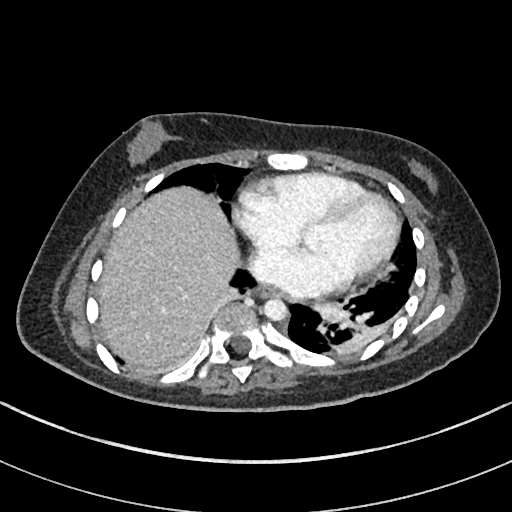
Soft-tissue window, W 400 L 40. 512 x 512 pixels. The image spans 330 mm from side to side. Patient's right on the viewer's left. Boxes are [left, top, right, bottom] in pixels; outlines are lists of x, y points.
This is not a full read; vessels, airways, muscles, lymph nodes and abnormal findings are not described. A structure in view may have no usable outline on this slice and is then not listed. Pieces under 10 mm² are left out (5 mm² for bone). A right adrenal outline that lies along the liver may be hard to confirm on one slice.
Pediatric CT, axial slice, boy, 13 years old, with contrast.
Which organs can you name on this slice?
Spinal canal, right lung, left lung, heart, esophagus and liver.
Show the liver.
Outline 181,187 197,190 217,204 233,234 238,262 225,280 225,292 209,322 190,349 179,359 164,365 140,365 118,355 104,333 99,294 105,257 112,237 133,210 156,194.
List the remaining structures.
Spinal canal: [233, 337, 251, 354]
Right lung: outline 205,164 222,164 225,166 238,168 242,171 241,178 229,198 224,199 221,197 217,184 213,189 202,189 188,183 179,183 166,187 161,186 162,183 174,173 191,166 202,166
Left lung: outline 294,304 306,306 319,315 321,321 318,328 323,334 329,333 332,336 339,331 347,331 349,333 349,337 339,343 332,344 327,350 321,352 311,351 299,345 293,341 288,334 288,324 291,316 290,307; outline 404,227 408,227 411,231 416,256 415,271 407,291 407,299 392,316 380,323 370,324 368,321 372,313 370,311 354,311 355,304 352,300 379,283 386,281 396,270 394,253
Heart: outline 304,169 338,171 368,180 391,198 401,214 397,241 382,269 349,291 322,298 298,297 261,277 233,215 234,198 241,185 252,176
Esophagus: [260, 285, 282, 297]
Skeleton: [86, 298, 98, 322]; [91, 260, 102, 280]; outline 98,344 102,345 112,357 116,364 118,370 117,372 112,371 102,361 97,352; [112, 208, 125, 227]; [145, 174, 163, 191]; outline 207,338 209,338 209,341 207,343 207,354 195,366 192,374 188,378 174,382 163,382 161,380 165,375 183,365 197,351 201,341; [200, 367, 205, 376]; [210, 328, 229, 363]; [233, 366, 251, 381]; outline 253,329 256,329 260,333 263,337 263,343 271,351 277,352 284,356 291,362 291,365 278,365 265,355 261,355 255,359 251,358 249,356 249,352 252,348 252,343 250,339 243,333 247,330; outline 268,324 270,324 277,332 296,345 309,352 324,355 332,360 333,363 328,365 315,366 296,361 293,358 289,349 277,345 267,339 266,334 262,330 262,326 266,327; [268, 154, 306, 169]; [361, 340, 383, 359]; [388, 183, 404, 202]; [393, 317, 407, 337]; [405, 296, 418, 315]; [413, 228, 424, 248]; outline 439,305 442,305 444,307 443,313 438,318 433,319 414,333 413,331 422,324 434,309; [414, 269, 425, 286]
Outer skin contour: outline 179,112 219,112 295,124 363,128 398,136 430,151 461,183 493,242 499,268 500,297 488,326 466,352 412,385 344,405 275,413 189,411 140,403 97,389 36,357 26,348 18,333 18,299 62,205 89,166 127,129 148,116